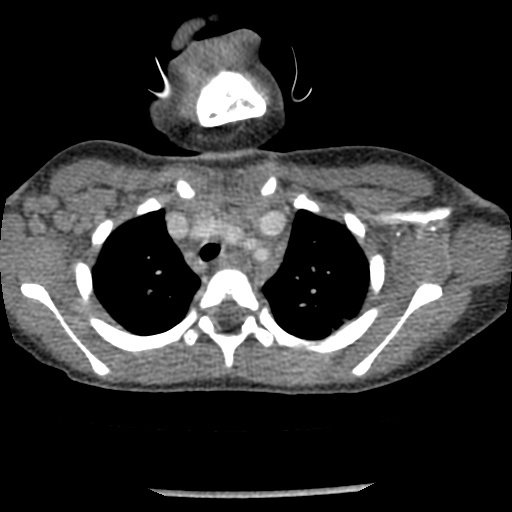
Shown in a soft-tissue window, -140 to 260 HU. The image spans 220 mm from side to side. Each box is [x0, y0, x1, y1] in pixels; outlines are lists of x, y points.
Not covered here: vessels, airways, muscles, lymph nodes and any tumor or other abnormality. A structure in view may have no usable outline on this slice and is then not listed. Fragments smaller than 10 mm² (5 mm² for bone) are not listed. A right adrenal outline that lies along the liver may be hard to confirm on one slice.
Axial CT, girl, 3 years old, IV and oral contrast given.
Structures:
The right lung is at outline 158,210 163,211 167,233 199,279 199,286 177,323 158,333 141,335 122,325 101,303 94,291 93,269 106,240 117,228. The spinal canal is at [213, 300, 242, 330]. Left lung at outline 300,210 344,226 365,256 369,271 367,290 357,313 317,339 299,337 282,328 268,301 268,282 284,259 292,224. Skeleton: outline 24,283 35,283 43,287 63,321 80,343 105,365 108,369 107,373 102,375 97,373 93,369 84,351 69,335 52,310 39,300 28,297 23,294 21,286; [75, 263, 91, 301]; outline 192,311 195,312 196,317 184,331 185,334 189,330 192,330 197,335 192,344 188,344 182,334 175,341 160,347 135,352 125,350 109,342 98,333 90,322 92,318 95,318 123,332 135,336 146,337 161,334 170,330 183,321; [92, 220, 112, 244]; [137, 198, 160, 213]; [177, 180, 194, 198]; [198, 74, 264, 125]; outline 264,308 283,331 295,338 315,345 335,335 367,311 375,309 377,314 358,338 339,349 323,353 309,349 305,345 288,346 280,344 275,337 266,346 253,332 250,332 235,347 232,354 232,363 229,366 226,365 222,348 198,325 200,318 207,316 216,334 237,336 242,332 242,326 249,316 253,317 259,328 267,329 260,320 260,314; outline 225,269 237,270 246,277 258,304 255,310 240,305 230,294 227,293 215,305 208,307 202,307 200,305 211,279 218,272; [261, 177, 275, 195]; [294, 194, 318, 211]; [344, 213, 364, 236]; outline 425,283 435,284 439,286 441,288 441,295 438,298 419,306 411,312 401,324 395,334 376,355 366,371 360,375 353,373 353,369 366,358 392,331 408,308 417,289; [370, 255, 384, 291]. Outer skin contour at outline 224,30 245,31 257,40 283,97 284,121 280,139 285,146 301,149 369,145 399,150 436,166 510,216 510,302 492,323 433,365 411,376 373,389 337,394 249,391 150,393 107,389 65,375 36,359 20,345 1,305 1,208 41,166 75,144 110,140 142,148 157,148 161,139 153,120 152,107 170,56 179,42 193,32.